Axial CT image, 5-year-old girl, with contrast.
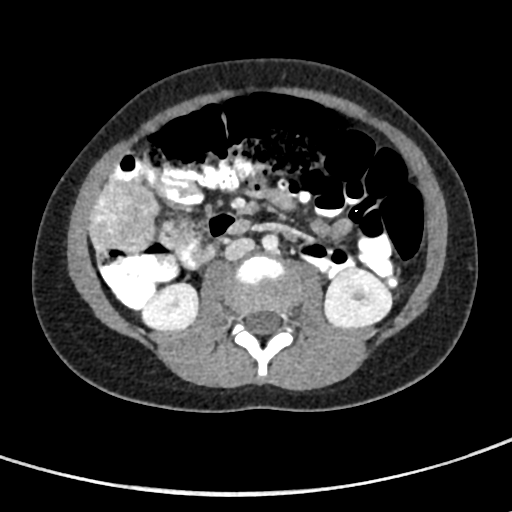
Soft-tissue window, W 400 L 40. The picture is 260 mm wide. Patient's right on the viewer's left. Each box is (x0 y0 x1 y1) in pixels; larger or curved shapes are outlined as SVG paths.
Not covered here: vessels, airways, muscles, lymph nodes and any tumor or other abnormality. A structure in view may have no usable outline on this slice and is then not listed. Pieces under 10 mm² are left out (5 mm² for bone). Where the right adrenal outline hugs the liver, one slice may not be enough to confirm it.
Structures:
Small bowel: outline M132 149L136 150L141 163L151 173L204 190L206 197L195 211L199 218L227 210L252 220L251 225L242 233L226 235L215 257L199 269L184 268L174 249L159 240H151L133 252L115 246L94 247L89 236L92 203L115 164Z; outline M312 170L321 171L343 183H360L364 193L375 202L397 272L399 284L395 289L357 263L348 264L327 277L295 249L296 242L310 232L303 210L281 209L269 201L251 198L239 191L250 182L283 175H302Z
Large bowel: outline M155 242L175 254L180 266V274L175 279L159 285L143 301L141 308L134 311L106 285L96 266L94 253L98 249L109 248L126 254H135Z; outline M251 90L289 92L319 100L402 154L412 180L423 194L426 210L425 240L411 263H403L397 256L386 232L379 204L359 179L344 181L317 165L300 173L249 179L235 191L222 192L193 181L156 173L146 166L139 146L154 128L195 106Z
Right kidney: (142 282 198 330)
Left kidney: outline M349 267L366 270L384 284L391 294L392 301L389 311L374 324L345 328L332 324L326 317L324 300L328 287L340 272Z
Bone: outline M238 326H240L250 334L256 340L261 348H264L275 336L282 332H287L290 335L291 340L287 345L269 359L267 362L265 373L261 374L258 370V363L256 359L236 340L234 330Z; (238 256 281 283)
Body surface (skin): outline M255 57L306 59L346 70L393 99L441 148L467 194L477 241V283L463 331L444 360L419 381L381 399L343 409L179 411L144 405L106 393L79 377L62 361L47 340L36 315L31 286L32 260L46 204L78 153L106 121L141 90L186 68Z